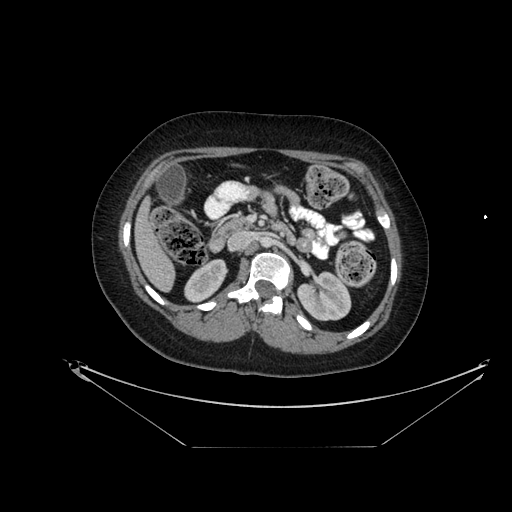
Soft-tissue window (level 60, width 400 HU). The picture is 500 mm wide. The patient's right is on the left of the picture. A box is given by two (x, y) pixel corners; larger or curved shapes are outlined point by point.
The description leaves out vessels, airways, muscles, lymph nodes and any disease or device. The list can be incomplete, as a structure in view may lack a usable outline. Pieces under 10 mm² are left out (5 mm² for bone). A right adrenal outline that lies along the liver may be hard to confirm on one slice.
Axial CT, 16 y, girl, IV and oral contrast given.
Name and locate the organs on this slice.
[{"structure": "liver", "location": ["outline (146, 195) (149, 195) (151, 199) (148, 215) (149, 223) (159, 245) (170, 260) (175, 271) (173, 285) (168, 292) (161, 291) (150, 282) (140, 265) (136, 252) (134, 237) (135, 221) (140, 204)", "(228, 163)-(248, 167)"], "area": "20.3 cm²"},
{"structure": "large intestine", "location": ["(150, 205)-(208, 265)", "(305, 164)-(349, 209)", "(335, 240)-(376, 287)", "(337, 230)-(347, 239)"], "area": "51.7 cm²"},
{"structure": "gallbladder", "location": ["(156, 163)-(185, 204)"], "area": "9.1 cm²"},
{"structure": "right kidney", "location": ["(184, 259)-(227, 302)"], "area": "11.5 cm²"},
{"structure": "small intestine", "location": ["outline (227, 180) (251, 184) (270, 192) (275, 199) (277, 218) (297, 239) (303, 236) (302, 229) (310, 228) (311, 225) (306, 220) (292, 219) (289, 201) (283, 194) (274, 191) (276, 185) (292, 190) (304, 208) (318, 212) (327, 222) (336, 226) (342, 223) (343, 214) (349, 215) (359, 210) (365, 221) (364, 227) (369, 228) (375, 238) (365, 242) (355, 237) (351, 228) (342, 227) (334, 232) (338, 242) (329, 248) (327, 259) (320, 259) (310, 252) (302, 252) (290, 245) (284, 232) (271, 228) (271, 216) (253, 201) (236, 202) (222, 216) (213, 220) (204, 212) (204, 203) (214, 190)"], "area": "43.5 cm²"},
{"structure": "duodenum", "location": ["outline (239, 216) (244, 217) (253, 225) (253, 228) (233, 232) (227, 237) (223, 247) (220, 250) (216, 252) (211, 251) (208, 246) (210, 238) (218, 231) (224, 223) (228, 220)"], "area": "6.7 cm²"},
{"structure": "spinal canal", "location": ["(255, 280)-(275, 297)"]},
{"structure": "left kidney", "location": ["(296, 272)-(350, 320)"], "area": "18.1 cm²"},
{"structure": "bones", "location": ["(123, 223)-(129, 245)", "outline (146, 286) (150, 287) (164, 302) (162, 304) (155, 300) (149, 294) (146, 289)", "(198, 301)-(215, 310)", "outline (262, 253) (276, 254) (284, 259) (290, 269) (288, 274) (288, 281) (285, 286) (278, 289) (270, 280) (258, 279) (254, 284) (254, 288) (258, 293) (257, 299) (251, 298) (248, 301) (240, 302) (236, 297) (229, 297) (228, 294) (230, 292) (242, 288) (248, 282) (252, 260) (257, 255)", "(262, 296)-(282, 313)", "outline (299, 315) (308, 322) (310, 325) (310, 329) (304, 328) (299, 323) (297, 320) (297, 317)", "outline (365, 322) (368, 322) (369, 325) (362, 333) (352, 338) (349, 338) (347, 336)", "(378, 214)-(389, 227)", "(391, 259)-(397, 283)"]},
{"structure": "skin surface", "location": ["outline (207, 110) (327, 116) (362, 128) (387, 150) (423, 217) (429, 244) (429, 273) (419, 314) (405, 339) (386, 359) (362, 369) (315, 377) (264, 377) (200, 369) (158, 354) (145, 345) (116, 313) (98, 283) (92, 260) (92, 218) (100, 193) (118, 165) (152, 130) (177, 116)"]}]